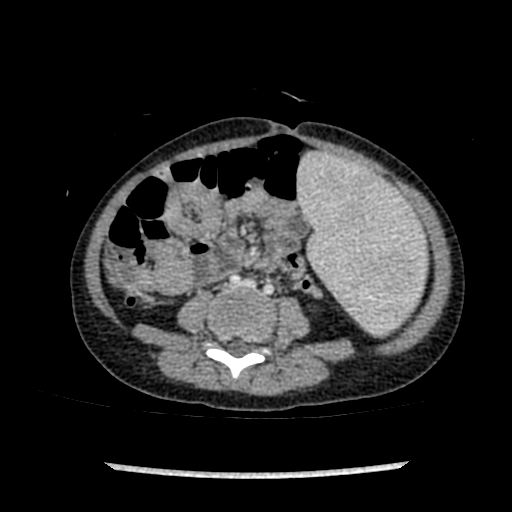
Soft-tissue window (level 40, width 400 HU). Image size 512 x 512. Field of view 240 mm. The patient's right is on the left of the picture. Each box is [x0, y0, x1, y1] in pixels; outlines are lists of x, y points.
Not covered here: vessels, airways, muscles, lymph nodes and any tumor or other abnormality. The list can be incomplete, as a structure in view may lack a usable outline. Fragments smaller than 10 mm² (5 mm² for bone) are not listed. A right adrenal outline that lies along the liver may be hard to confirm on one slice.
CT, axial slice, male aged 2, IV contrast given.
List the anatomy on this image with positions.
- Spleen: outline 311,151 329,152 375,172 401,193 419,220 428,252 425,283 411,313 390,333 377,336 362,327 332,294 308,259 307,244 314,229 299,203 297,173 301,157
- Small bowel: outline 245,145 254,146 269,159 285,153 299,155 295,171 295,198 299,211 310,226 303,241 296,248 279,253 272,264 238,269 207,286 172,296 143,289 141,284 148,263 149,246 142,220 126,202 126,196 143,178 170,162
- Large bowel: outline 123,204 137,217 146,247 145,266 137,285 139,298 130,307 125,305 123,301 123,292 107,279 103,264 106,232 113,215; [256, 133, 306, 156]; outline 289,252 294,252 302,257 305,269 312,276 323,293 322,299 317,299 299,290 294,285 291,275 280,268 280,258
- Bone: outline 211,348 222,350 235,358 241,358 249,353 257,353 262,355 264,359 260,362 246,366 239,372 236,377 234,377 227,365 219,360 210,357 206,353
- Body surface (skin): outline 231,117 260,118 283,127 319,122 344,128 393,154 410,167 435,195 459,242 464,267 464,299 459,323 449,345 420,377 390,393 356,401 274,412 230,411 167,401 145,394 113,376 89,351 76,325 70,293 72,255 88,218 108,190 152,151 198,126